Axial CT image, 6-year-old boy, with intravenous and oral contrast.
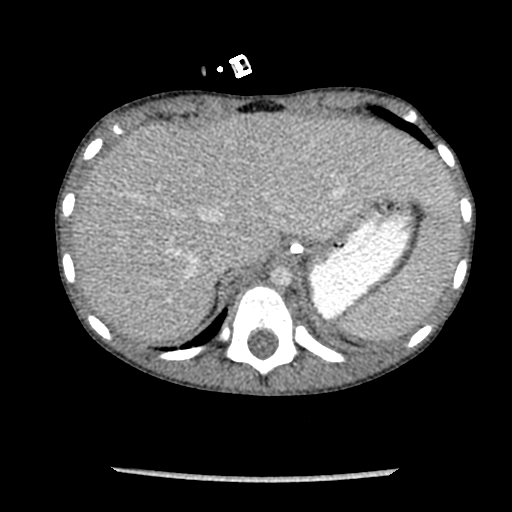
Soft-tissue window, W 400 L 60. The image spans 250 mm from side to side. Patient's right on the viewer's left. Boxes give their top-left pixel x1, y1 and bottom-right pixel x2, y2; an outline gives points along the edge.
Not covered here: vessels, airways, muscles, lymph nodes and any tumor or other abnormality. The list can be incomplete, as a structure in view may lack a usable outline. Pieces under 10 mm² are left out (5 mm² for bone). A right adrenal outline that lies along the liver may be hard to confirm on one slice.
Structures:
- Spinal canal: x1=247 y1=327 x2=278 y2=360
- Right lung: outline [220, 315, 222, 315, 223, 318, 216, 332, 203, 343, 198, 345, 195, 344, 193, 340, 209, 327]
- Left lung: outline [374, 108, 382, 108, 405, 122, 412, 124, 421, 132, 427, 141, 421, 141, 409, 132, 398, 127, 379, 115, 374, 110]; 1.2 cm²
- Esophagus: x1=284 y1=239 x2=309 y2=264; 1.3 cm²
- Liver: outline [290, 111, 351, 112, 369, 116, 399, 130, 440, 159, 454, 188, 458, 210, 399, 195, 382, 197, 359, 210, 325, 241, 288, 233, 279, 240, 269, 258, 220, 274, 208, 312, 193, 329, 180, 337, 164, 342, 141, 343, 113, 329, 84, 294, 72, 245, 78, 196, 86, 176, 102, 152, 147, 122, 217, 113]; 125.7 cm²
- Spleen: outline [431, 208, 455, 214, 460, 225, 457, 263, 432, 312, 418, 327, 394, 341, 363, 342, 338, 333, 334, 328, 338, 322, 406, 266, 416, 246, 423, 217]; 18.3 cm²
- Stomach: outline [391, 199, 406, 200, 421, 209, 407, 258, 391, 276, 336, 321, 325, 323, 314, 310, 304, 289, 304, 267, 318, 246, 359, 213]; 20.4 cm²
- Bones: x1=62 y1=194 x2=74 y2=215; x1=62 y1=254 x2=74 y2=281; x1=84 y1=139 x2=102 y2=159; x1=88 y1=316 x2=110 y2=339; x1=114 y1=126 x2=119 y2=133; x1=162 y1=348 x2=199 y2=360; x1=222 y1=329 x2=229 y2=339; outline [257, 286, 272, 289, 280, 296, 291, 318, 291, 340, 295, 348, 291, 361, 279, 364, 265, 372, 261, 372, 246, 362, 235, 361, 227, 354, 232, 342, 233, 323, 242, 296] with a hole [257, 327, 270, 328, 279, 340, 275, 352, 264, 360, 254, 356, 249, 351, 246, 342, 250, 331]; outline [298, 326, 303, 326, 306, 331, 316, 341, 339, 354, 342, 357, 342, 359, 340, 361, 333, 362, 327, 361, 301, 345, 295, 339, 296, 328]; x1=407 y1=113 x2=415 y2=121; x1=408 y1=325 x2=430 y2=347; x1=438 y1=145 x2=454 y2=166; x1=453 y1=260 x2=466 y2=287; x1=460 y1=198 x2=471 y2=221
- Skin surface: outline [328, 86, 367, 88, 402, 100, 449, 145, 461, 165, 475, 206, 473, 254, 463, 292, 435, 338, 406, 363, 370, 381, 328, 393, 279, 397, 206, 391, 165, 381, 129, 365, 95, 341, 80, 322, 62, 284, 54, 235, 58, 192, 68, 165, 86, 133, 119, 106, 170, 90, 279, 95]